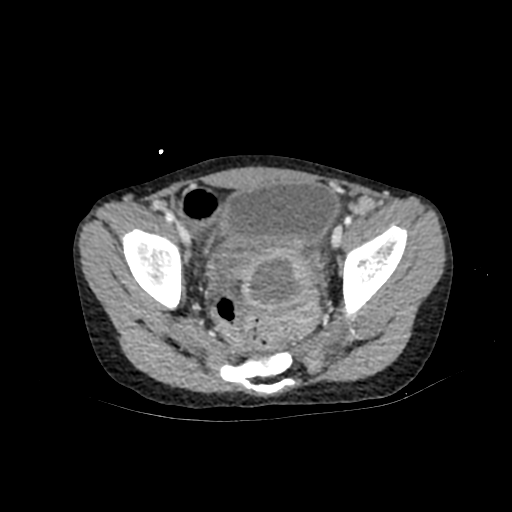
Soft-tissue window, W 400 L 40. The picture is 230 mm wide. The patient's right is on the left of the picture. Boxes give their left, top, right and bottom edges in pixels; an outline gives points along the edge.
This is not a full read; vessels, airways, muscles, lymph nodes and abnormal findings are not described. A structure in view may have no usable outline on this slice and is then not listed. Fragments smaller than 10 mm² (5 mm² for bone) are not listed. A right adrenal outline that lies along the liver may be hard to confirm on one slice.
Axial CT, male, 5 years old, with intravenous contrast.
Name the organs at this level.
Large intestine, rectum and urinary bladder.
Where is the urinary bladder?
Outline (290, 180) (323, 184) (337, 197) (335, 216) (318, 240) (309, 243) (283, 240) (236, 243) (224, 235) (221, 213) (232, 194) (260, 184).
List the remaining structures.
Large intestine: left=179, top=186, right=220, bottom=233; left=303, top=283, right=318, bottom=303
Rectum: outline (224, 294) (233, 294) (247, 307) (261, 312) (280, 312) (299, 304) (313, 304) (318, 308) (319, 316) (310, 333) (287, 347) (268, 352) (245, 351) (233, 345) (224, 336) (212, 315) (212, 304)
Bones: outline (135, 229) (165, 238) (176, 247) (180, 258) (181, 289) (179, 301) (174, 307) (168, 307) (156, 300) (136, 281) (132, 274) (124, 254) (123, 238); outline (280, 353) (287, 353) (291, 357) (291, 362) (285, 369) (275, 374) (254, 375) (246, 378) (252, 385) (255, 386) (260, 384) (271, 385) (284, 379) (290, 379) (293, 381) (292, 384) (286, 384) (276, 391) (257, 391) (250, 387) (246, 387) (240, 382) (225, 380) (220, 374) (220, 369) (225, 365) (238, 367) (249, 361) (261, 361) (262, 363) (272, 356); outline (393, 225) (406, 232) (404, 249) (397, 265) (370, 298) (356, 311) (348, 314) (343, 294) (343, 269) (348, 254) (381, 235)
Skin surface: outline (237, 155) (284, 156) (330, 166) (415, 193) (438, 211) (451, 246) (449, 296) (437, 339) (427, 360) (402, 389) (385, 397) (353, 403) (187, 409) (147, 399) (118, 382) (103, 367) (86, 329) (76, 283) (74, 240) (82, 220) (98, 201) (117, 190) (206, 160)